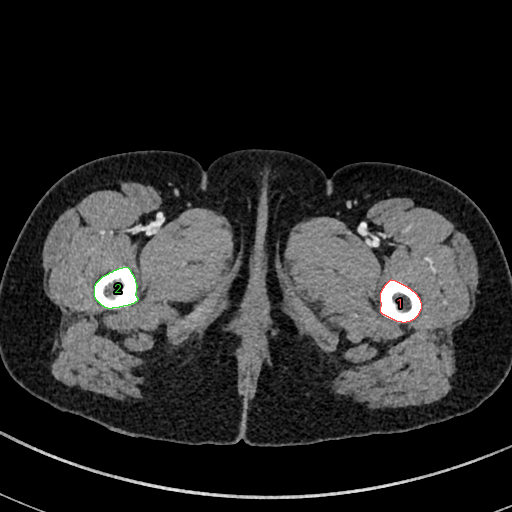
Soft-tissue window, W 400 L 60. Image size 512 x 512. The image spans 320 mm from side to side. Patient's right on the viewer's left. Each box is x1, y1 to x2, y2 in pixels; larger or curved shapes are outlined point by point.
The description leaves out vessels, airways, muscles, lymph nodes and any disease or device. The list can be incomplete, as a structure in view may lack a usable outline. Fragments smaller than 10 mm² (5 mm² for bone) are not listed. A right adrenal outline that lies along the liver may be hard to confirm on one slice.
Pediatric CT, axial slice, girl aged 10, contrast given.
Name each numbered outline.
1: left proximal femur
2: right proximal femur
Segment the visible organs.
- Right proximal femur: outline [122, 267, 128, 267, 133, 274, 137, 285, 135, 294, 138, 299, 134, 303, 128, 305, 112, 308, 104, 307, 94, 297, 94, 285, 102, 276]
- Left proximal femur: outline [391, 279, 407, 286, 419, 297, 421, 302, 421, 309, 414, 319, 406, 322, 396, 321, 380, 312, 380, 292, 384, 285]
- Skin surface: outline [246, 149, 290, 152, 329, 172, 359, 162, 398, 164, 436, 176, 464, 193, 490, 223, 510, 262, 510, 375, 476, 408, 446, 421, 403, 433, 281, 447, 244, 443, 182, 445, 132, 437, 58, 411, 22, 388, 1, 365, 1, 269, 26, 220, 48, 190, 75, 168, 113, 154, 166, 150, 208, 163, 230, 152]